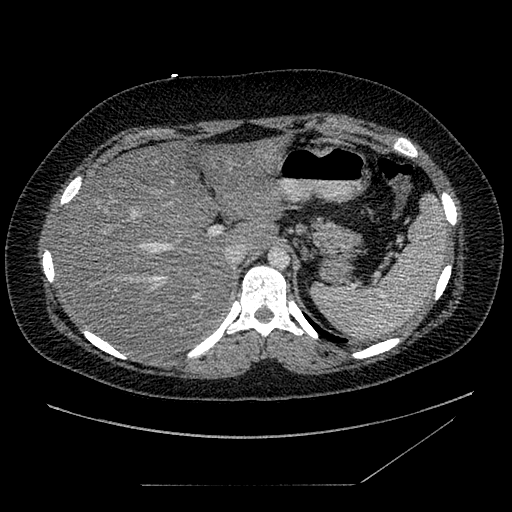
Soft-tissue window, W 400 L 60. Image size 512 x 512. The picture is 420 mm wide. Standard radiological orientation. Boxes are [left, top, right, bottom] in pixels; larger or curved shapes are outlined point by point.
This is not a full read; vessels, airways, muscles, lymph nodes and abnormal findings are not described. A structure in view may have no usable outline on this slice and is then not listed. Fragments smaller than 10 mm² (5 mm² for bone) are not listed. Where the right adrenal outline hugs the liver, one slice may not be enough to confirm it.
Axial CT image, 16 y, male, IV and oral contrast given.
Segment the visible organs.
- Liver: outline 271,135 280,135 284,140 274,176 282,214 274,220 275,231 266,247 238,266 230,306 211,333 179,359 147,362 128,357 79,322 57,289 48,232 56,214 89,179 122,153 137,148 177,140 204,145 245,143
- Spinal canal: outline 262,307 269,309 272,313 271,318 266,322 260,321 255,315
- Stomach: outline 335,145 351,146 364,155 370,172 365,189 345,202 320,197 297,202 288,200 280,183 280,167 285,154 298,147 324,149; outline 327,259 341,259 349,262 352,265 352,270 345,281 342,283 336,283 328,281 322,277 320,273 320,264 323,260
- Spleen: outline 425,192 431,193 439,204 447,231 445,258 427,294 401,325 386,333 357,335 338,329 312,301 310,286 319,282 344,288 365,288 380,280 404,250 408,232 418,218 419,200
- Pancreas: outline 320,223 328,223 347,228 356,233 359,236 360,240 358,244 355,246 338,247 324,239 319,234 317,226
- Large intestine: outline 379,156 394,157 412,162 415,165 413,182 408,196 405,212 399,218 393,218 394,198 390,188 380,174 376,165 376,159
- Skeleton: outline 45,252 48,252 51,256 53,265 53,278 51,280 48,279 46,276 42,263; outline 76,178 80,179 80,185 78,190 68,201 63,203 61,199 64,191 70,183; outline 85,332 90,332 97,336 109,344 124,357 117,357 99,348 86,337; outline 259,266 272,268 283,277 286,301 293,302 298,307 317,335 312,337 305,331 298,335 278,327 266,335 252,327 233,332 226,328 211,347 199,355 190,356 190,352 220,326 234,302 241,297 244,277 251,269 with a hole 263,305 266,305 274,315 267,323 260,322 254,317 256,310; outline 393,338 396,338 398,340 397,343 386,351 368,357 354,356 355,353 362,351 370,346; outline 400,138 405,139 414,147 416,151 415,155 405,154 395,148 394,146; outline 447,266 449,266 451,269 449,278 441,294 438,297 436,297 437,282 442,271; outline 443,194 448,195 455,206 456,218 454,223 451,223 446,218 442,203
- Outer skin contour: outline 289,68 316,68 350,74 408,96 443,124 477,163 499,208 503,257 493,301 472,338 442,361 376,387 342,395 275,403 245,400 199,403 142,397 77,375 43,357 25,338 14,316 3,256 8,227 20,194 53,146 97,104 140,84 171,76 223,76